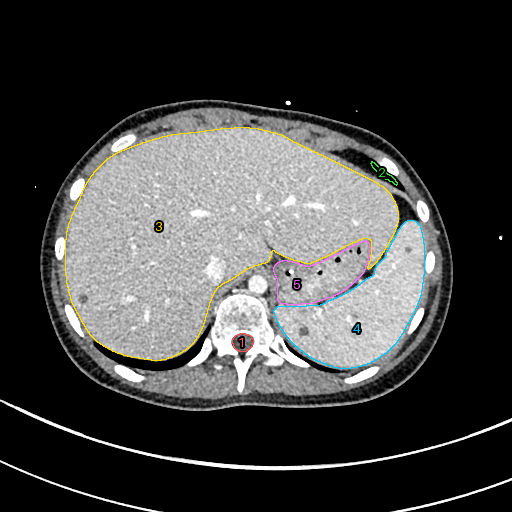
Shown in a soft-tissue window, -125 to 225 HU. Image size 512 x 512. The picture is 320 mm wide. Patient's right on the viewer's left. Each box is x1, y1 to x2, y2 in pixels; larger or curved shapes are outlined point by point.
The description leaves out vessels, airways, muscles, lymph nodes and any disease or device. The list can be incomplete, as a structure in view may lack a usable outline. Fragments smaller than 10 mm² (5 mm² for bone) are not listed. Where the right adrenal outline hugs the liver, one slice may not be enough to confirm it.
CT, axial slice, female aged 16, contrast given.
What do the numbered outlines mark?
1: vertebral canal
2: left lung
3: liver
4: spleen
5: stomach
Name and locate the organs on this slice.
The vertebral canal is at outline [240, 333, 250, 335, 253, 339, 252, 346, 246, 351, 239, 351, 235, 349, 233, 346, 233, 337]. The right lung is at outline [200, 340, 201, 345, 199, 350, 190, 359, 176, 367, 169, 367, 166, 369, 147, 369, 144, 367, 135, 367, 132, 365, 127, 365, 116, 360, 107, 353, 113, 353, 122, 358, 131, 358, 133, 360, 142, 360, 146, 362, 167, 362, 169, 360, 173, 360, 185, 354, 194, 347]. The left lung is at outline [371, 161, 391, 175, 395, 179, 397, 184, 396, 185, 391, 181, 385, 179, 372, 167, 370, 163]. Liver: outline [234, 127, 258, 128, 281, 134, 383, 186, 391, 194, 398, 211, 397, 226, 387, 246, 368, 269, 371, 241, 367, 238, 311, 263, 290, 259, 273, 250, 267, 262, 246, 269, 216, 289, 198, 336, 182, 352, 166, 359, 151, 360, 123, 355, 103, 346, 89, 334, 76, 312, 65, 275, 66, 231, 86, 182, 107, 158, 131, 146, 171, 134]. Spleen at outline [407, 220, 416, 221, 421, 228, 424, 275, 415, 311, 397, 342, 374, 361, 351, 368, 327, 365, 295, 346, 279, 326, 273, 310, 277, 306, 319, 305, 358, 285, 374, 273, 398, 229]. Stomach: outline [365, 240, 370, 247, 367, 264, 358, 279, 346, 289, 312, 303, 286, 304, 277, 300, 277, 279, 273, 271, 277, 262, 287, 260, 309, 266]. Bone at x1=55 y1=237 x2=64 y2=259; outline [66, 305, 69, 305, 74, 311, 80, 324, 80, 329, 83, 333, 82, 336, 74, 329, 69, 322, 65, 312]; x1=70 y1=179 x2=84 y2=200; x1=111 y1=135 x2=135 y2=151; outline [117, 365, 121, 365, 130, 369, 142, 376, 143, 379, 139, 381, 131, 381, 126, 379, 117, 373, 114, 369]; outline [236, 294, 251, 296, 261, 302, 266, 310, 266, 320, 273, 335, 275, 337, 278, 335, 291, 353, 308, 364, 307, 367, 293, 364, 285, 358, 281, 363, 269, 365, 266, 363, 270, 358, 257, 353, 245, 374, 243, 388, 239, 391, 234, 360, 238, 358, 243, 362, 249, 358, 247, 352, 254, 343, 254, 338, 244, 332, 237, 333, 231, 339, 236, 355, 219, 355, 217, 347, 212, 342, 205, 359, 195, 365, 188, 365, 201, 351, 205, 340, 212, 340, 212, 329, 220, 304]; outline [374, 366, 376, 366, 378, 370, 368, 378, 354, 383, 348, 383, 345, 381, 346, 378, 354, 376, 361, 371]; x1=380 y1=158 x2=398 y2=175; x1=408 y1=308 x2=423 y2=333; x1=416 y1=201 x2=429 y2=221; x1=425 y1=252 x2=434 y2=272. The body surface (skin) is at outline [186, 100, 228, 100, 276, 109, 292, 108, 346, 122, 381, 137, 409, 163, 431, 195, 443, 222, 451, 251, 453, 283, 439, 336, 427, 358, 406, 381, 388, 393, 351, 405, 267, 407, 243, 404, 211, 411, 181, 411, 123, 397, 93, 381, 68, 356, 48, 314, 40, 278, 42, 237, 54, 199, 78, 161, 121, 120, 146, 108].